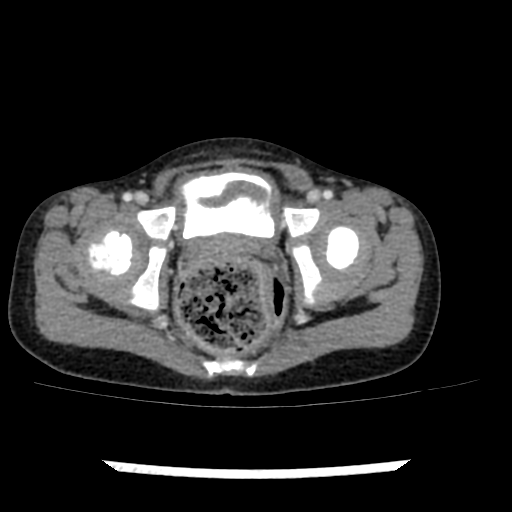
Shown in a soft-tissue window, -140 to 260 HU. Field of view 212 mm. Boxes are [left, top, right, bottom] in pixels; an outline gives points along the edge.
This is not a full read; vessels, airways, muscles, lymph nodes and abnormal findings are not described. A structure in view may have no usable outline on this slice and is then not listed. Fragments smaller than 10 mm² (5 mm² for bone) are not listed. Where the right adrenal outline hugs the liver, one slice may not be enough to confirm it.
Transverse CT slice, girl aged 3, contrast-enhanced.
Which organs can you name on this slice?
Bladder, rectum, uterus with cervix, head of the right femur and head of the left femur.
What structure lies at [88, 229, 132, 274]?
Head of the right femur.
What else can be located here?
Bladder: outline 230,167 255,169 273,181 279,202 277,233 272,238 223,233 181,241 178,238 175,195 177,180 193,172
Rectum: outline 223,252 244,252 261,258 277,272 284,287 285,307 279,329 262,349 246,357 221,358 202,351 182,333 172,311 172,293 184,270 196,260
Uterus with cervix: [209, 237, 258, 250]
Head of the left femur: [326, 227, 357, 268]
Remaining bones: outline 154,246 158,248 164,248 165,255 159,269 157,282 158,305 155,309 148,309 131,302 134,296 132,288 147,269 149,263 149,251; [138, 206, 175, 239]; [204, 361, 242, 374]; [284, 208, 319, 236]; outline 302,245 305,245 309,248 311,259 316,266 321,278 311,294 313,298 312,302 306,300 302,274 293,254 293,249
Body surface (skin): outline 219,137 254,138 283,146 334,170 383,186 416,207 435,240 441,291 433,332 413,362 391,375 339,388 269,397 220,397 159,392 79,379 49,367 22,346 12,329 8,300 18,241 34,210 63,190 125,174 185,144